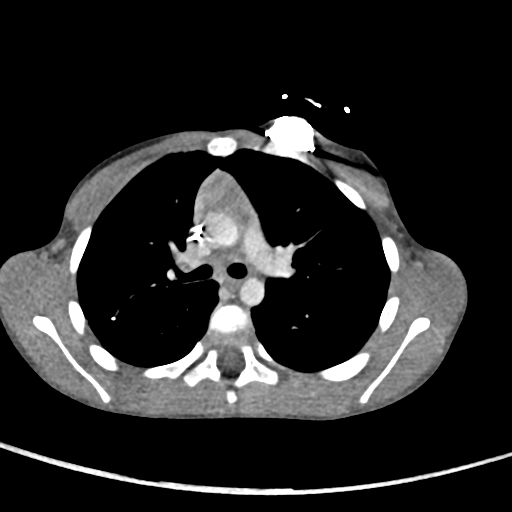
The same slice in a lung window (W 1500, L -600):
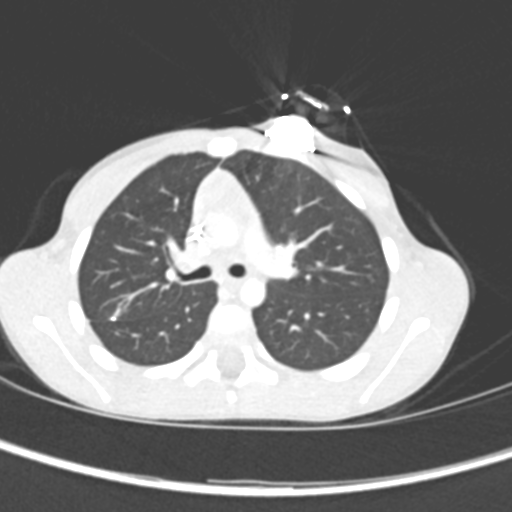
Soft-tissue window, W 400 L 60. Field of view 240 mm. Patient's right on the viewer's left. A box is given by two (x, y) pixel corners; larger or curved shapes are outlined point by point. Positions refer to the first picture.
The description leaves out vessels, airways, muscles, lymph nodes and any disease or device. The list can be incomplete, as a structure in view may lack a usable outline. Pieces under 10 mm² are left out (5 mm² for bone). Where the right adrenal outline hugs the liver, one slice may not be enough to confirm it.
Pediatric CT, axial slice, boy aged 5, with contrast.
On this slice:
The right lung is at outline (240, 150) (253, 153) (252, 195) (232, 172) (215, 166) (197, 186) (182, 248) (171, 237) (165, 242) (171, 259) (165, 270) (166, 282) (162, 290) (173, 282) (182, 286) (210, 281) (216, 284) (217, 300) (207, 316) (205, 330) (178, 359) (158, 365) (137, 365) (125, 361) (104, 346) (80, 301) (78, 272) (98, 219) (139, 174) (167, 156) (203, 152) (224, 160) with a hole (153, 281) (158, 283) (154, 288) (140, 292) (129, 301) (126, 299) (129, 293). Thymus: (194, 170)-(253, 223). The vertebral canal is at (218, 345)-(245, 376). Esophagus: (224, 279)-(241, 292). Left lung at outline (242, 150) (294, 160) (310, 168) (362, 212) (377, 233) (389, 273) (383, 305) (366, 339) (354, 353) (338, 363) (309, 370) (291, 367) (275, 359) (256, 332) (252, 311) (265, 299) (268, 281) (293, 278) (298, 273) (294, 265) (296, 253) (330, 226) (317, 229) (297, 243) (291, 238) (286, 243) (274, 243) (266, 233) (260, 212) (238, 179) (238, 154). Bone: outline (35, 316) (43, 316) (50, 320) (55, 328) (58, 337) (69, 354) (76, 363) (90, 375) (109, 396) (108, 401) (105, 402) (102, 399) (96, 388) (74, 367) (59, 345) (48, 334) (38, 329) (34, 325) (33, 319); (68, 301)-(84, 333); (70, 228)-(90, 272); (90, 345)-(116, 370); outline (199, 342) (202, 346) (202, 352) (177, 376) (173, 378) (168, 376) (151, 378) (145, 375) (145, 372) (151, 368) (168, 365) (182, 359) (189, 354); outline (212, 350) (216, 353) (216, 367) (219, 372) (218, 380) (216, 381) (209, 377) (205, 377) (199, 380) (194, 385) (189, 385) (185, 381) (184, 377) (190, 374) (202, 363) (207, 357) (208, 353); (208, 138)-(235, 155); (210, 306)-(247, 332); outline (243, 346) (250, 347) (255, 359) (269, 370) (275, 372) (277, 375) (277, 380) (275, 383) (270, 384) (254, 380) (241, 386) (236, 385) (235, 382) (246, 366) (244, 353) (242, 350); (258, 344)-(271, 361); outline (361, 353) (368, 354) (367, 361) (364, 366) (351, 377) (344, 380) (335, 381) (327, 379) (323, 376) (322, 372) (325, 370) (341, 364); (336, 181)-(364, 207); outline (419, 317) (425, 317) (429, 320) (428, 327) (415, 335) (407, 343) (395, 363) (373, 389) (367, 400) (365, 402) (361, 402) (360, 398) (364, 392) (385, 369) (402, 344) (412, 322); (380, 297)-(398, 331); (382, 238)-(399, 271). Body surface (skin): outline (282, 117) (299, 118) (329, 140) (365, 155) (383, 177) (409, 232) (422, 244) (449, 258) (460, 270) (466, 286) (465, 310) (445, 356) (429, 378) (389, 405) (329, 421) (118, 417) (79, 403) (47, 384) (1, 331) (1, 261) (46, 242) (57, 230) (75, 187) (90, 170) (111, 155) (159, 136) (188, 131) (252, 129).